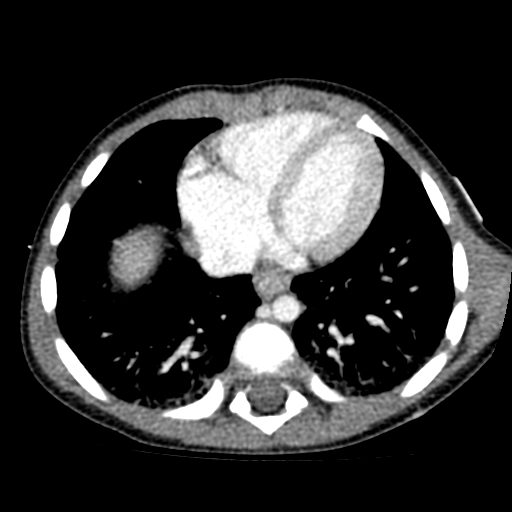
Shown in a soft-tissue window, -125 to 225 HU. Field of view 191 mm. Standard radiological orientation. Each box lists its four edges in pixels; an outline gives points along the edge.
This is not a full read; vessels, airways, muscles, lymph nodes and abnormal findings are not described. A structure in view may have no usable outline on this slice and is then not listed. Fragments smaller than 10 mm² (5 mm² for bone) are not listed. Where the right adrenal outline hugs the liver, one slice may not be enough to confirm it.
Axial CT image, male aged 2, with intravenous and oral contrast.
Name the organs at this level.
Spinal canal, right lung, left lung, heart, esophagus and liver.
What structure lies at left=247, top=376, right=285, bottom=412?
Spinal canal.
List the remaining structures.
- Right lung: outline (209, 118) (218, 120) (220, 125) (186, 151) (175, 171) (174, 210) (135, 219) (105, 240) (101, 261) (97, 265) (99, 273) (95, 277) (98, 301) (120, 308) (144, 293) (153, 295) (157, 285) (165, 281) (170, 268) (190, 260) (212, 280) (248, 280) (258, 302) (251, 307) (249, 316) (225, 338) (230, 348) (223, 364) (216, 356) (223, 340) (207, 339) (208, 329) (199, 325) (191, 314) (185, 322) (191, 331) (173, 335) (162, 349) (158, 350) (149, 343) (141, 349) (124, 349) (113, 357) (112, 363) (126, 361) (121, 371) (114, 374) (100, 362) (82, 359) (60, 326) (56, 269) (61, 260) (58, 250) (74, 209) (125, 142) (158, 122)
- Left lung: outline (382, 143) (410, 168) (437, 216) (451, 253) (453, 295) (442, 331) (433, 340) (415, 341) (411, 347) (404, 347) (398, 342) (381, 316) (364, 311) (364, 322) (385, 333) (391, 342) (387, 349) (374, 351) (365, 349) (354, 333) (336, 317) (316, 320) (318, 309) (292, 284) (299, 276) (312, 274) (334, 263) (363, 238) (382, 206) (387, 169) with a hole (381, 261) (385, 271) (394, 278) (392, 284) (376, 279); left=294, top=323, right=308, bottom=349
- Heart: outline (283, 111) (333, 114) (371, 137) (383, 163) (381, 190) (373, 217) (347, 249) (320, 266) (294, 270) (262, 265) (252, 271) (232, 275) (208, 273) (200, 263) (196, 244) (178, 205) (177, 182) (182, 164) (188, 153) (214, 132) (243, 120)
- Esophagus: left=253, top=269, right=285, bottom=300
- Liver: left=111, top=227, right=162, bottom=290
- Bones: left=40, top=267, right=56, bottom=312; left=50, top=204, right=69, bottom=244; outline (58, 339) (62, 340) (71, 350) (79, 362) (99, 386) (105, 396) (105, 399) (100, 399) (91, 394) (70, 373) (59, 356) (56, 347) (56, 340); left=82, top=154, right=107, bottom=185; outline (216, 380) (219, 380) (221, 383) (223, 388) (223, 396) (217, 407) (209, 415) (196, 419) (186, 419) (164, 415) (167, 412) (187, 406) (200, 400) (212, 388); outline (291, 391) (296, 391) (299, 393) (306, 400) (307, 404) (302, 407) (296, 414) (285, 420) (271, 433) (264, 432) (256, 425) (230, 409) (230, 405) (236, 395) (239, 392) (242, 392) (249, 404) (249, 413) (252, 416) (264, 417) (281, 415) (286, 412) (286, 402); left=236, top=323, right=293, bottom=372; left=311, top=375, right=342, bottom=400; left=357, top=115, right=387, bottom=139; outline (441, 353) (445, 354) (446, 359) (441, 369) (435, 376) (419, 391) (412, 395) (403, 396) (402, 392) (404, 388) (414, 375) (429, 361); left=422, top=172, right=449, bottom=223; left=446, top=301, right=467, bottom=344; left=453, top=243, right=468, bottom=291
- Skin surface: outline (280, 77) (338, 82) (382, 102) (417, 133) (458, 179) (490, 228) (510, 242) (511, 282) (506, 305) (510, 304) (510, 309) (489, 356) (463, 385) (419, 417) (367, 441) (328, 452) (238, 456) (174, 451) (139, 443) (83, 417) (39, 383) (26, 361) (20, 335) (20, 303) (26, 263) (36, 229) (54, 192) (84, 148) (104, 128) (137, 105) (187, 85) (240, 83)